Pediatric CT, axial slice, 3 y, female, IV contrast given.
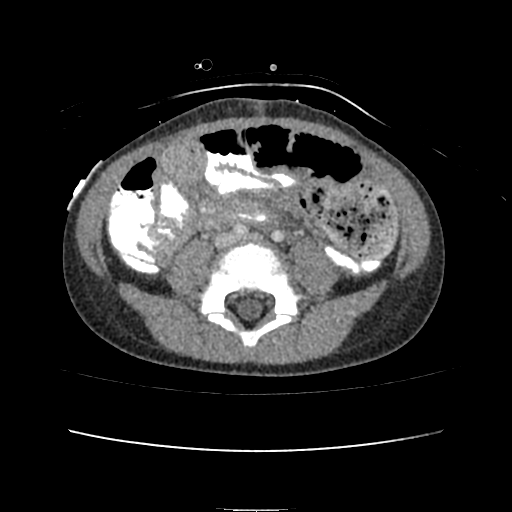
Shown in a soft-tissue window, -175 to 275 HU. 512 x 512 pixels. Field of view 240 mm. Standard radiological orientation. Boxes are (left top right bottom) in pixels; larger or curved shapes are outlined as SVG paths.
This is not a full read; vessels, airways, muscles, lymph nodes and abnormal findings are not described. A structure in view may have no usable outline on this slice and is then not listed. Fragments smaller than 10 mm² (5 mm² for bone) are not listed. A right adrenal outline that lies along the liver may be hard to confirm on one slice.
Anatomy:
Small intestine: outline M266 122L306 130L352 146L363 158V171L343 183L312 180L297 185L291 192L290 207L271 229L241 222L223 229L203 230L187 239L173 253H167L164 241L151 233L157 220V175L161 151L179 140L210 130Z
Large intestine: outline M146 156H153L158 162L153 200L155 218L149 230V234L163 244L161 268L156 274L143 273L127 265L112 247L107 227L110 202L120 178L133 163Z; outline M360 179L375 180L387 188L398 213V233L391 251L377 269L355 275L329 257L325 250L326 236L298 210L293 193L307 183L342 185Z
Bones: outline M248 245L267 249L273 254L279 264L277 271L285 275L287 284L297 297V312L291 319L262 334L253 345H245L240 333L258 330L276 317L275 298L271 293L256 287H242L225 296L222 313L232 323L234 331L211 321L201 309L202 297L210 285L212 275L220 269L224 257L230 251Z
Skin surface: outline M223 96L287 98L328 112L392 154L421 183L435 208L442 231L443 277L429 316L405 344L372 361L324 373L293 377L228 375L181 369L133 356L104 340L81 318L68 293L62 256L66 217L75 189L96 165L150 129L198 104Z